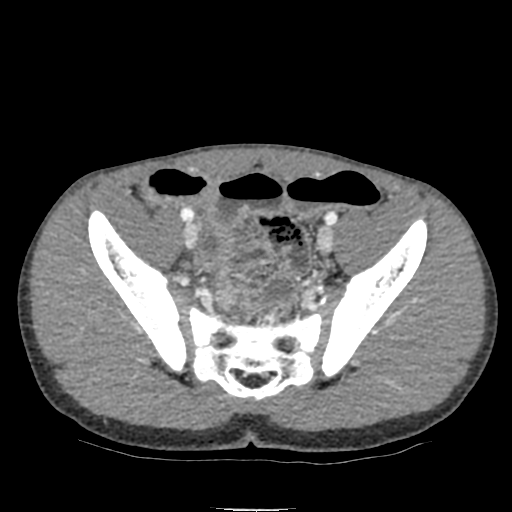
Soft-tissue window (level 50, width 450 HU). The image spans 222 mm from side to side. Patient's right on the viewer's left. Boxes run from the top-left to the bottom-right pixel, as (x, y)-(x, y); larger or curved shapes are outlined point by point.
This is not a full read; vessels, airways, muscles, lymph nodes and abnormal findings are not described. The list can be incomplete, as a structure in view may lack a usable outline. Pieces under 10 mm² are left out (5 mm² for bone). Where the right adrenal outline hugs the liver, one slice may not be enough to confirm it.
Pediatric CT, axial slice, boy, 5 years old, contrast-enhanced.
Structures:
The large intestine is at (141, 166)-(212, 206); (255, 274)-(299, 316); outline (342, 169) (357, 170) (376, 183) (383, 192) (381, 202) (371, 210) (353, 205) (333, 205) (308, 223) (298, 220) (291, 214) (285, 198) (285, 187) (291, 178) (303, 175) (322, 178). Small intestine at outline (248, 172) (266, 174) (282, 182) (287, 213) (307, 231) (311, 266) (303, 275) (285, 272) (268, 275) (253, 300) (255, 314) (240, 320) (218, 309) (211, 276) (199, 274) (194, 269) (193, 256) (201, 233) (195, 213) (213, 194) (214, 178). Bones: outline (96, 210) (105, 216) (138, 258) (167, 280) (166, 288) (180, 317) (177, 325) (185, 344) (186, 357) (180, 370) (173, 369) (162, 358) (98, 265) (88, 233) (88, 220); outline (193, 307) (206, 315) (217, 316) (227, 326) (254, 328) (283, 326) (296, 318) (302, 320) (319, 314) (322, 322) (318, 341) (313, 351) (306, 353) (313, 370) (311, 378) (300, 385) (288, 384) (277, 393) (260, 399) (235, 396) (213, 379) (199, 379) (193, 367) (197, 346) (189, 320) (189, 311) with a hole (220, 327) (237, 341) (230, 348) (216, 350) (208, 344) (211, 334) with a hole (283, 335) (295, 337) (300, 349) (291, 354) (277, 351) (272, 342) with a hole (231, 367) (247, 372) (275, 370) (278, 375) (261, 388) (250, 389) (233, 378) (228, 372); outline (419, 219) (426, 226) (426, 243) (412, 277) (346, 363) (332, 375) (326, 375) (322, 369) (322, 357) (330, 336) (333, 312) (344, 296) (347, 284) (355, 275) (377, 263). Skin surface at outline (236, 143) (312, 148) (361, 167) (401, 174) (435, 188) (460, 211) (473, 230) (493, 277) (497, 325) (489, 357) (478, 379) (461, 403) (445, 418) (408, 439) (356, 452) (303, 454) (262, 449) (163, 452) (104, 439) (67, 417) (46, 398) (36, 381) (22, 340) (17, 294) (26, 253) (49, 210) (72, 184) (97, 170) (166, 158) (203, 146).